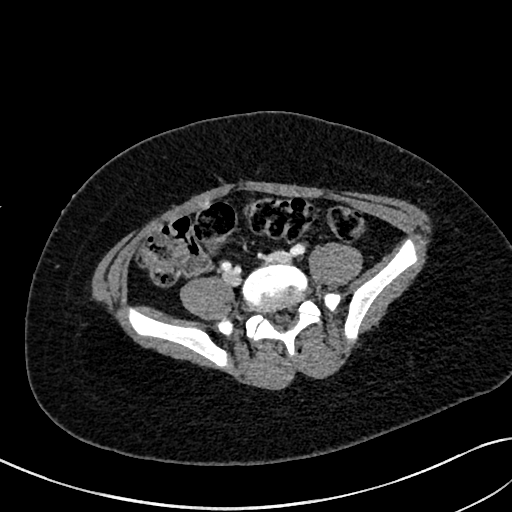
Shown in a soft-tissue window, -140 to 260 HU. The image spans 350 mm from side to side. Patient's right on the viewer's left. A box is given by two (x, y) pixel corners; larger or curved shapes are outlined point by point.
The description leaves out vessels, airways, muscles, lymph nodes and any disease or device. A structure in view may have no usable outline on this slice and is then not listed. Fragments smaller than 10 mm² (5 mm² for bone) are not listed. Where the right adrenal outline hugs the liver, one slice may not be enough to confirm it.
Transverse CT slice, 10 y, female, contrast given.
Outlined structures:
Large bowel: outline (151, 233) (156, 235) (165, 250) (168, 262) (178, 271) (177, 281) (171, 286) (159, 287) (152, 283) (149, 279) (149, 271) (146, 268) (140, 267) (135, 261) (136, 252) (140, 244); (192, 200)-(237, 255); outline (263, 197) (306, 199) (315, 206) (315, 219) (308, 230) (293, 243) (288, 243) (280, 238) (274, 239) (267, 235) (256, 235) (250, 230) (249, 221) (243, 208) (246, 204); (326, 204)-(366, 243); area 32.7 cm²
Small bowel: outline (187, 214) (191, 219) (189, 230) (202, 250) (211, 259) (212, 265) (203, 273) (185, 276) (182, 274) (179, 267) (170, 260) (168, 250) (161, 240) (160, 229) (164, 223); area 8.9 cm²
Bone: outline (131, 309) (165, 324) (201, 330) (217, 347) (225, 352) (226, 364) (220, 366) (187, 346) (169, 339) (138, 333) (129, 319); (218, 321)-(231, 334); outline (278, 264) (297, 269) (305, 279) (305, 287) (299, 290) (294, 285) (288, 285) (278, 293) (279, 295) (275, 294) (270, 296) (266, 295) (264, 292) (262, 293) (259, 304) (254, 304) (249, 301) (243, 292) (243, 287) (248, 277) (260, 268); outline (305, 301) (310, 301) (316, 306) (319, 310) (319, 319) (316, 322) (308, 324) (296, 334) (293, 342) (294, 352) (292, 354) (290, 354) (285, 343) (281, 339) (264, 337) (255, 340) (252, 337) (248, 336) (246, 322) (255, 315) (260, 315) (265, 320) (267, 320) (272, 327) (280, 333) (285, 333) (293, 329) (300, 318) (299, 307); (325, 294)-(339, 310); outline (408, 240) (413, 244) (416, 260) (383, 287) (373, 299) (361, 319) (356, 336) (354, 338) (349, 338) (345, 333) (345, 325) (354, 293) (378, 274) (394, 258)
Body surface (skin): outline (262, 110) (313, 116) (383, 138) (439, 169) (480, 206) (511, 243) (510, 379) (488, 393) (439, 415) (351, 449) (324, 457) (301, 458) (260, 467) (208, 468) (153, 463) (130, 459) (81, 442) (57, 425) (37, 402) (28, 380) (24, 355) (24, 324) (30, 285) (58, 217) (77, 190) (100, 167) (138, 142) (193, 122)